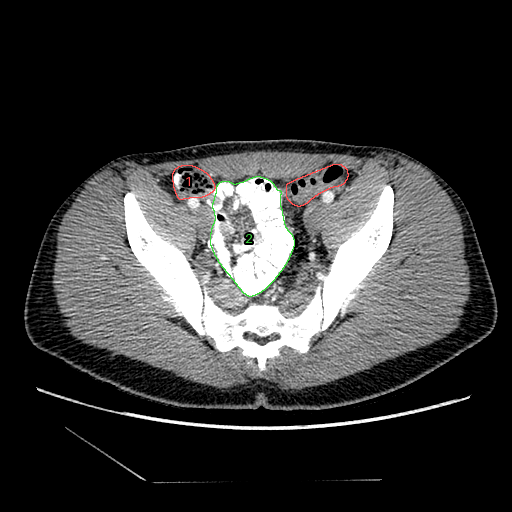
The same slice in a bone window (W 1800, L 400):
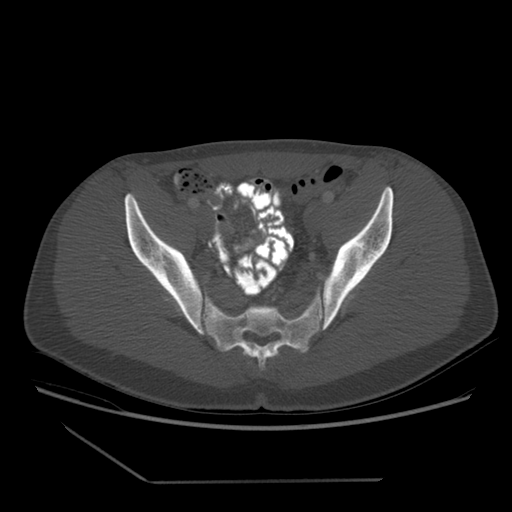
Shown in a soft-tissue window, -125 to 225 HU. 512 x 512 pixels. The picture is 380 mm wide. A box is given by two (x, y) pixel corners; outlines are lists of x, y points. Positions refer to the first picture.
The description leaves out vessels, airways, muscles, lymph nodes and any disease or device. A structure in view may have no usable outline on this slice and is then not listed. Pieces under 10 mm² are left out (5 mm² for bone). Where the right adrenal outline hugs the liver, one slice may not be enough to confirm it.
CT, axial slice, male, 15 years old, with intravenous and oral contrast.
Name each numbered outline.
1: large intestine
2: small intestine
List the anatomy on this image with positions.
Small intestine: outline (255, 176) (270, 180) (281, 191) (283, 219) (293, 236) (294, 246) (275, 279) (261, 292) (248, 296) (218, 262) (210, 245) (210, 233) (215, 219) (212, 203) (217, 184) (221, 181) (235, 184)
Large intestine: (172, 165)-(215, 199); outline (332, 164) (341, 164) (347, 169) (348, 176) (343, 184) (331, 187) (319, 193) (307, 203) (300, 206) (292, 204) (287, 199) (287, 183)
Bones: outline (386, 186) (393, 192) (392, 229) (386, 250) (347, 294) (329, 325) (310, 337) (306, 351) (283, 345) (277, 355) (266, 359) (263, 368) (255, 357) (245, 355) (239, 346) (221, 351) (211, 336) (199, 333) (189, 322) (187, 314) (178, 307) (176, 299) (137, 259) (126, 231) (124, 198) (131, 193) (155, 233) (183, 253) (202, 294) (220, 310) (236, 316) (253, 305) (272, 306) (289, 319) (299, 316) (318, 290) (324, 287) (339, 247) (366, 224) with a hole (246, 330) (260, 335) (276, 331) (282, 337) (260, 346) (241, 337)
Skin surface: outline (234, 140) (316, 140) (376, 146) (401, 152) (432, 170) (457, 194) (473, 224) (497, 309) (495, 323) (488, 335) (405, 387) (327, 411) (169, 407) (106, 385) (41, 351) (26, 331) (26, 295) (46, 229) (70, 194) (94, 172) (123, 156)